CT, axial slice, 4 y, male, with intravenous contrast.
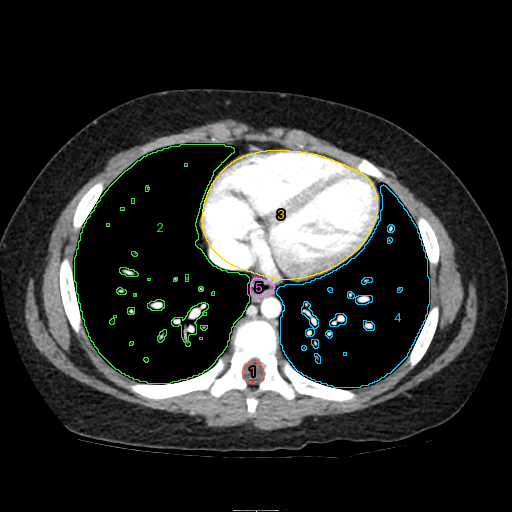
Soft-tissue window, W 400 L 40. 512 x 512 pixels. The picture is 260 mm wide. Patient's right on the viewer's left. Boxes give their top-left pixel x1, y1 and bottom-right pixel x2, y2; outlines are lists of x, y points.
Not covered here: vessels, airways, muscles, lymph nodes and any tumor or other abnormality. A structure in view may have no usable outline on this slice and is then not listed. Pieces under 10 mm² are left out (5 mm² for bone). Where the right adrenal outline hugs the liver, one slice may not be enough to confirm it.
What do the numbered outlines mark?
1: spinal canal
2: right lung
3: heart
4: left lung
5: esophagus
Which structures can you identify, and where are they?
- Right lung: outline [180, 144, 224, 144, 234, 148, 234, 152, 213, 172, 207, 186, 195, 223, 198, 233, 195, 244, 214, 266, 249, 277, 249, 302, 233, 324, 227, 346, 208, 369, 170, 383, 147, 383, 115, 369, 90, 340, 76, 293, 74, 257, 82, 227, 108, 187, 143, 156] with a hole [121, 267, 138, 274, 122, 274, 119, 271] with a hole [157, 299, 164, 302, 160, 310, 147, 306] with a hole [202, 302, 208, 307, 194, 322, 196, 332, 188, 335, 190, 344, 187, 346, 181, 336, 181, 325, 174, 326, 171, 321, 175, 317, 183, 320, 193, 306]
- Heart: outline [266, 150, 300, 151, 324, 156, 357, 170, 370, 180, 376, 193, 377, 213, 369, 234, 357, 250, 320, 273, 277, 279, 234, 266, 211, 248, 201, 221, 204, 200, 211, 184, 234, 160]
- Spinal canal: x1=242 y1=361 x2=264 y2=382
- Esophagus: x1=250 y1=277 x2=274 y2=297
- Left lung: outline [383, 184, 397, 197, 417, 227, 427, 258, 427, 314, 407, 356, 390, 373, 360, 387, 333, 387, 297, 371, 284, 354, 280, 344, 280, 317, 284, 306, 276, 290, 285, 284, 302, 284, 319, 278, 353, 258, 364, 247, 380, 219, 380, 186] with a hole [359, 295, 370, 295, 372, 300, 358, 304, 355, 298] with a hole [305, 301, 318, 320, 315, 328, 301, 312] with a hole [337, 313, 342, 313, 346, 321, 331, 326, 329, 322]
- Bones: outline [64, 261, 67, 261, 71, 270, 75, 297, 79, 311, 79, 323, 77, 330, 71, 324, 65, 312, 61, 298, 59, 274, 60, 268]; outline [97, 184, 101, 185, 101, 192, 82, 223, 76, 227, 74, 225, 74, 215, 78, 204, 90, 189]; outline [254, 320, 266, 322, 274, 331, 273, 355, 277, 363, 276, 369, 282, 380, 292, 389, 294, 396, 291, 399, 278, 391, 260, 388, 265, 377, 266, 366, 255, 356, 242, 366, 245, 387, 231, 388, 217, 397, 211, 392, 213, 382, 206, 389, 157, 399, 149, 398, 133, 389, 133, 386, 137, 385, 165, 385, 190, 380, 208, 372, 221, 361, 223, 366, 214, 377, 215, 381, 220, 379, 231, 367, 231, 360, 236, 351, 235, 340, 238, 330]; x1=246 y1=398 x2=257 y2=412; outline [286, 365, 288, 365, 294, 371, 308, 380, 331, 388, 347, 391, 352, 394, 352, 397, 346, 400, 330, 400, 305, 393, 300, 393, 294, 387, 292, 381, 286, 374, 284, 369]; x1=358 y1=160 x2=381 y2=177; outline [435, 308, 437, 309, 437, 323, 432, 338, 423, 355, 417, 362, 412, 364, 410, 357, 414, 346, 429, 314]; outline [421, 219, 425, 220, 433, 230, 438, 243, 439, 255, 437, 261, 435, 262, 429, 259, 424, 246, 424, 242, 419, 227, 419, 222]
- Skin surface: outline [181, 89, 284, 92, 351, 106, 402, 128, 428, 147, 458, 177, 479, 206, 499, 244, 510, 273, 510, 299, 489, 358, 469, 395, 451, 417, 435, 427, 398, 441, 338, 441, 290, 451, 135, 447, 85, 437, 59, 418, 22, 358, 1, 300, 1, 229, 44, 166, 87, 124, 140, 96]